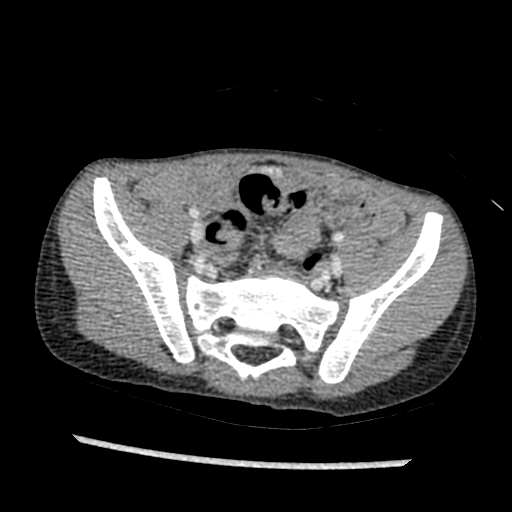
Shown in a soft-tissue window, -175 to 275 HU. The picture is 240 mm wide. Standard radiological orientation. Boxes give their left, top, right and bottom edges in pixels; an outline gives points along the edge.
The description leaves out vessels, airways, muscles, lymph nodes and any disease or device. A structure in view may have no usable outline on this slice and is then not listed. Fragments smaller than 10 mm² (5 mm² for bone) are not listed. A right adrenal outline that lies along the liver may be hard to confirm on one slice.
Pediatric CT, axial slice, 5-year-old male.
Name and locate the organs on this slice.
[{"structure": "large intestine", "location": ["outline (228, 165) (280, 166) (356, 179) (391, 198) (404, 212) (405, 221) (394, 235) (381, 240) (336, 229) (331, 237) (331, 253) (310, 278) (271, 270) (236, 273) (203, 256) (203, 212) (198, 205) (152, 200) (137, 191) (138, 182) (156, 172) (190, 166)"]},
{"structure": "bones", "location": ["outline (103, 177) (110, 183) (118, 211) (133, 236) (148, 249) (167, 257) (173, 265) (178, 301) (194, 356) (188, 362) (178, 361) (174, 357) (160, 335) (138, 282) (97, 226) (93, 185) (96, 178)", "outline (191, 276) (207, 284) (245, 278) (289, 279) (319, 298) (336, 302) (336, 318) (327, 326) (315, 351) (306, 347) (300, 333) (288, 323) (277, 327) (277, 339) (272, 345) (233, 344) (230, 347) (233, 356) (253, 367) (276, 358) (287, 348) (295, 357) (293, 365) (269, 369) (257, 377) (248, 374) (242, 378) (231, 365) (206, 353) (199, 345) (198, 337) (204, 333) (224, 338) (237, 323) (224, 315) (216, 318) (208, 329) (199, 332) (196, 329) (186, 302) (188, 278)", "outline (428, 212) (442, 216) (440, 240) (433, 262) (419, 279) (384, 310) (358, 349) (344, 377) (335, 383) (324, 381) (319, 374) (319, 367) (324, 353) (344, 322) (349, 301) (379, 287) (401, 267) (416, 244)"]},
{"structure": "skin surface", "location": ["outline (218, 148) (281, 149) (330, 157) (429, 191) (453, 209) (465, 231) (473, 259) (476, 314) (465, 353) (441, 384) (419, 397) (391, 407) (359, 415) (332, 416) (117, 383) (76, 369) (50, 351) (36, 320) (36, 270) (48, 220) (73, 178) (92, 162) (104, 158) (159, 158)"]}]